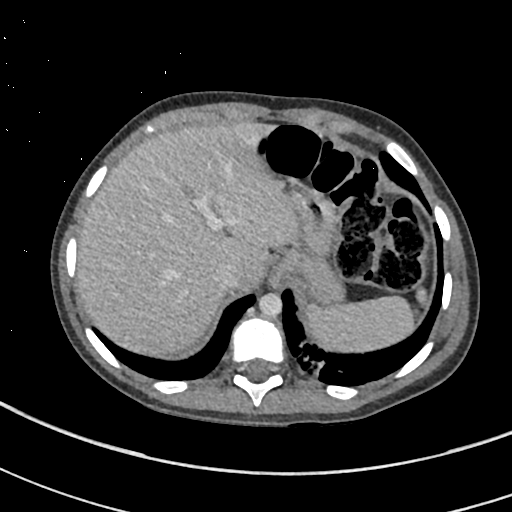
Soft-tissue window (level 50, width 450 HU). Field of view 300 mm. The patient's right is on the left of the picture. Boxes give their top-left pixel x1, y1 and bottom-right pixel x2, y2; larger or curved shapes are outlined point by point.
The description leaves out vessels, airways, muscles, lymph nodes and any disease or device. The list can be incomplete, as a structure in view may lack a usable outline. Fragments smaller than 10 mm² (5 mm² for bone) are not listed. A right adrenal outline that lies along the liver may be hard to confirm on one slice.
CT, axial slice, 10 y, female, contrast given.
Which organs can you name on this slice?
Spinal canal, right lung, left lung, liver, spleen, stomach and large intestine.
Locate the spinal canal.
At x1=244 y1=358 x2=270 y2=383.
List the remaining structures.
- Right lung: outline [250, 295, 254, 297, 254, 301, 231, 328, 227, 346, 219, 360, 212, 369, 200, 377, 192, 379, 151, 377, 121, 361, 102, 339, 104, 337, 122, 350, 154, 360, 164, 362, 188, 360, 201, 352, 212, 339, 224, 311, 237, 300]
- Left lung: outline [284, 291, 289, 291, 291, 293, 293, 297, 293, 305, 295, 307, 295, 311, 293, 313, 295, 316, 295, 320, 301, 325, 303, 329, 303, 333, 300, 336, 301, 338, 296, 345, 299, 349, 296, 354, 294, 354, 290, 349, 288, 340, 286, 338, 284, 322, 282, 320, 282, 313, 284, 311, 284, 302, 282, 300, 282, 294]; outline [440, 273, 442, 282, 439, 308, 425, 342, 414, 355, 389, 373, 364, 383, 337, 385, 320, 379, 320, 371, 328, 362, 325, 359, 312, 359, 304, 349, 306, 345, 314, 346, 317, 352, 320, 350, 326, 354, 360, 354, 363, 356, 403, 342, 426, 319, 434, 300]; outline [382, 153, 388, 154, 413, 177, 421, 191, 423, 199, 421, 199, 409, 189, 403, 187, 390, 177, 380, 160, 380, 156]
- Liver: outline [224, 123, 273, 125, 257, 140, 256, 152, 261, 165, 284, 188, 293, 203, 298, 219, 297, 235, 288, 245, 269, 251, 265, 273, 257, 287, 240, 291, 231, 289, 225, 294, 206, 331, 189, 349, 157, 357, 123, 347, 95, 325, 78, 292, 76, 261, 84, 217, 112, 167, 140, 143, 176, 128]
- Spleen: outline [420, 285, 427, 290, 428, 299, 414, 328, 394, 343, 368, 351, 332, 351, 316, 343, 308, 331, 305, 320, 308, 304, 330, 306, 393, 295, 402, 296, 411, 302]
- Stomach: outline [293, 183, 317, 193, 333, 208, 335, 230, 329, 263, 345, 288, 346, 295, 342, 301, 323, 305, 308, 301, 302, 279, 294, 274, 286, 274, 273, 289, 266, 282, 272, 268, 300, 238, 301, 218, 288, 190, 288, 186]
- Large intestine: outline [281, 123, 310, 126, 360, 156, 372, 157, 379, 165, 383, 190, 408, 195, 414, 200, 430, 238, 425, 274, 415, 287, 398, 293, 348, 283, 340, 276, 333, 262, 338, 230, 335, 205, 305, 184, 275, 177, 258, 153, 259, 140]
- Bones: x1=66 y1=239 x2=76 y2=276; outline [104, 166, 106, 168, 106, 172, 103, 179, 96, 190, 91, 195, 88, 196, 86, 194, 86, 190, 90, 180, 94, 174]; outline [86, 329, 89, 329, 110, 352, 117, 362, 119, 366, 118, 367, 109, 363, 96, 350, 86, 335]; x1=154 y1=381 x2=186 y2=394; x1=234 y1=318 x2=282 y2=362; outline [236, 375, 243, 376, 253, 384, 261, 384, 270, 377, 274, 375, 279, 375, 282, 379, 282, 382, 279, 385, 270, 388, 262, 396, 259, 404, 255, 405, 249, 393, 234, 382, 234, 377]; x1=327 y1=386 x2=356 y2=399; outline [392, 142, 399, 146, 412, 161, 417, 172, 415, 174, 410, 172, 388, 151, 387, 146]; outline [430, 342, 432, 346, 425, 359, 411, 371, 402, 376, 397, 377, 397, 374, 402, 368, 425, 345]; outline [436, 206, 442, 210, 447, 218, 450, 227, 450, 234, 448, 239, 445, 239, 443, 237, 438, 223, 436, 221, 434, 213, 434, 209]; x1=442 y1=273 x2=452 y2=308
- Skin surface: outline [211, 90, 323, 98, 354, 104, 393, 121, 419, 145, 463, 215, 475, 249, 479, 273, 479, 312, 475, 333, 464, 358, 446, 379, 415, 397, 352, 423, 260, 427, 201, 421, 150, 409, 109, 384, 81, 358, 58, 316, 50, 276, 52, 241, 64, 205, 91, 160, 133, 117, 170, 96]